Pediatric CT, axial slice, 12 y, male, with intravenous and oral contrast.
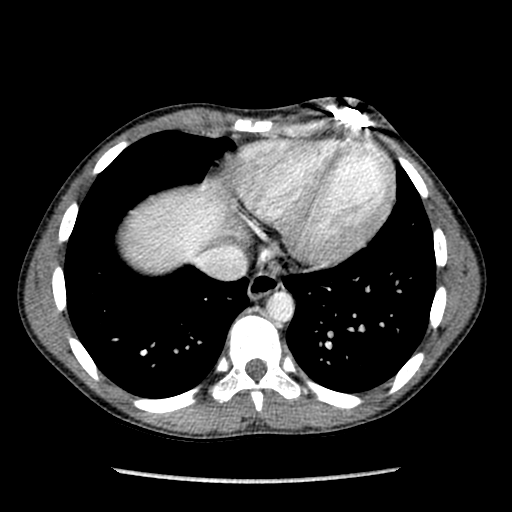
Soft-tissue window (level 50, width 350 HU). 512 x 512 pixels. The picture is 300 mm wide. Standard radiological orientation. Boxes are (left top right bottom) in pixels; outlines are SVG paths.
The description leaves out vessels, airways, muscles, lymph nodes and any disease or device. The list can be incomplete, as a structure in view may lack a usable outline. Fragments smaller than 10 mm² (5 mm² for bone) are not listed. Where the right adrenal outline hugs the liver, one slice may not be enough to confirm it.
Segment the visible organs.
Right lung: outline M168 131L210 140L227 138L231 142L211 161L200 179L161 187L129 207L111 233L109 263L126 269L136 278L149 281L163 280L189 266L219 282L245 279L247 304L232 319L217 358L198 382L174 395L147 397L133 393L111 379L82 342L70 317L64 272L70 237L80 208L96 179L127 148L148 136Z with a hole M190 330L196 339L204 342L202 345L198 346L189 339L186 334Z with a hole M114 335L120 337L121 340L107 344L106 342Z with a hole M154 340L156 346L149 357L142 358L137 354L141 347Z. The liver is at outline M208 180L220 182L235 197L239 208L238 232L220 245L203 249L191 262L169 273L147 276L134 270L122 257L117 239L118 229L126 216L152 194Z. Heart: outline M314 136H351L369 140L385 151L396 176L393 203L377 232L349 255L324 265H310L293 256L280 234L243 205L225 171L230 154L252 140Z. Spinal canal: outline M254 359H259L265 362L266 364V371L261 377H253L246 372V364Z. Esophagus: outline M258 273L270 274L276 278L277 288L262 300L252 301L248 297L247 289L252 277Z. Left lung: outline M399 170L407 175L417 192L431 231L435 272L427 323L415 348L392 375L359 391L332 389L311 377L288 345L286 335L300 303L284 280L288 276L330 270L367 248L390 217L398 200Z with a hole M397 277L400 279L398 286L403 291L401 294L395 292L393 285Z with a hole M359 323L368 328L363 334H352L345 329Z with a hole M328 329L336 334L334 346L331 350L318 348L317 342L325 337Z. Bones at outline M57 269H59L63 275V283L65 288V303L61 308H59L56 304L52 289V278Z; outline M72 205L76 206L77 208L75 220L69 235L66 238L62 239L60 237V225L64 214Z; outline M72 340H76L80 343L91 358L95 366V378L84 369L75 356L70 345V342Z; outline M122 142L125 145L116 156L103 169L100 171H96L95 167L100 158L108 150Z; outline M189 391L192 393L191 402L188 405L173 411L156 413L142 409L136 404L140 400H159L170 398Z; outline M246 316H258L270 322L274 327L280 347L279 366L282 368L286 359L291 362L292 369L286 370L285 374L299 388L297 396L287 398L274 389L261 386L260 381L267 371V365L264 360L257 357L250 359L244 368L253 381L251 387L238 390L227 400L217 399L213 395L217 386L227 384L225 378L233 368L230 356L232 329L239 320Z; (219 360 227 369); outline M239 120H248L253 124L257 122H269L271 125L266 131H246L236 128L235 125Z; (252 392 262 409); outline M314 384L335 392L353 396L358 400V402L352 407L347 408L332 405L323 401L319 397L312 387Z; outline M418 354L422 356V360L418 368L402 386L394 390V382L399 371L409 360Z; outline M402 159L406 160L411 164L422 179L427 190V193L425 195L421 194L416 188L408 173L402 166Z; outline M440 289H443L445 292V306L440 321L436 325H434L430 317V311L434 297L438 290Z; outline M438 230L443 234L445 239L447 257L443 264H439L436 261L434 249V234Z. Skin surface: outline M336 96L352 98L372 107L395 128L451 195L472 229L483 256L486 288L479 314L461 343L415 395L389 415L325 435L191 442L154 433L110 415L45 358L30 339L20 318L17 303L20 269L33 235L54 196L76 166L98 144L134 118L165 106L202 102L236 108H272Z.